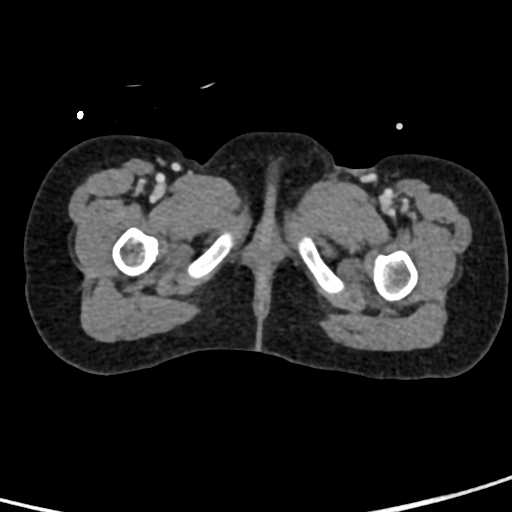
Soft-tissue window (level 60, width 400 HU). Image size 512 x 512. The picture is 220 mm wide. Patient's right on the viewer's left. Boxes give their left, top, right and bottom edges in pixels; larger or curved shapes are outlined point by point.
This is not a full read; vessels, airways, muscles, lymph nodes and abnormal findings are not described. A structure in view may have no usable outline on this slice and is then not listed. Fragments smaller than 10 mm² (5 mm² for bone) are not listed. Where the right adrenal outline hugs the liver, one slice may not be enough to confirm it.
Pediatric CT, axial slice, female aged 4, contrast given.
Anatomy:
Right proximal femur at left=112, top=227, right=157, bottom=276. Left proximal femur: left=373, top=250, right=418, bottom=301. The other bones are at outline (224, 234) (229, 235) (231, 242) (231, 245) (226, 254) (207, 273) (199, 277) (192, 276) (188, 271) (190, 265) (203, 255); outline (304, 238) (308, 238) (312, 242) (320, 259) (342, 283) (343, 286) (339, 291) (329, 292) (325, 290) (316, 279) (300, 252) (299, 246). Skin surface: outline (264, 130) (308, 136) (341, 162) (356, 167) (396, 154) (443, 158) (470, 170) (489, 189) (505, 227) (509, 262) (507, 307) (493, 342) (472, 367) (449, 377) (376, 379) (316, 369) (248, 351) (201, 351) (145, 369) (104, 375) (67, 363) (44, 342) (26, 301) (24, 234) (32, 203) (44, 177) (67, 150) (98, 136) (131, 134) (163, 140) (191, 156) (205, 156) (237, 136).